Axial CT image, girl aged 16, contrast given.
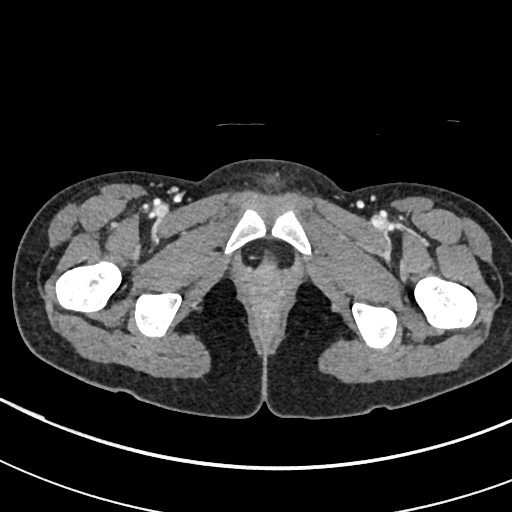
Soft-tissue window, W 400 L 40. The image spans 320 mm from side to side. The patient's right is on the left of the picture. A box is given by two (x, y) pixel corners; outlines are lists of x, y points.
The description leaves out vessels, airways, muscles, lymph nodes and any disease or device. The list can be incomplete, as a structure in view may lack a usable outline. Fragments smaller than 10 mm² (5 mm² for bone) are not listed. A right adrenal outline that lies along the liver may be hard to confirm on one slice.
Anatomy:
Right proximal femur at outline (101, 262) (114, 264) (121, 274) (118, 287) (109, 296) (105, 305) (97, 311) (76, 311) (61, 306) (55, 291) (57, 280) (71, 268) (89, 266). Left proximal femur at outline (432, 276) (463, 286) (473, 294) (476, 300) (476, 311) (472, 321) (467, 326) (439, 328) (429, 323) (414, 297) (414, 288) (421, 279). Other bones at (135, 293)-(181, 336); outline (247, 210) (254, 211) (260, 217) (265, 228) (265, 233) (262, 236) (248, 240) (229, 253) (226, 253) (225, 249) (228, 241); outline (289, 211) (293, 213) (309, 243) (310, 253) (308, 254) (303, 253) (288, 241) (272, 234) (272, 229) (277, 219); (352, 303)-(396, 348). Outer skin contour: outline (252, 158) (296, 162) (324, 174) (346, 189) (414, 182) (449, 190) (478, 204) (511, 237) (510, 366) (454, 391) (398, 409) (382, 408) (337, 419) (288, 419) (262, 410) (240, 419) (223, 419) (171, 411) (93, 387) (51, 367) (30, 350) (14, 316) (12, 270) (28, 225) (53, 196) (77, 182) (110, 172) (136, 170) (193, 180) (221, 166).